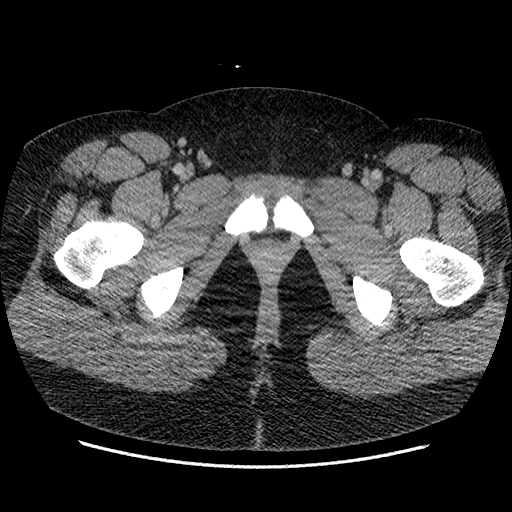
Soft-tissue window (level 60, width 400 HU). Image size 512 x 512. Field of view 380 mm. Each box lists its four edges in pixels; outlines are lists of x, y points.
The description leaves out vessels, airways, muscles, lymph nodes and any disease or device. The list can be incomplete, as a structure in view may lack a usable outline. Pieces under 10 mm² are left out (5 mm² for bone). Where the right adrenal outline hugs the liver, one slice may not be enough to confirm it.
Pediatric CT, axial slice, female, 14 years old, IV and oral contrast given.
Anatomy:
Right proximal femur: outline (90, 220) (126, 222) (133, 225) (142, 234) (144, 240) (140, 249) (132, 257) (106, 268) (97, 282) (89, 288) (83, 288) (72, 282) (58, 268) (54, 257) (66, 236)
Left proximal femur: outline (411, 238) (422, 238) (445, 244) (472, 257) (481, 267) (483, 275) (481, 285) (459, 305) (438, 304) (432, 297) (428, 285) (400, 258) (400, 248)
Other bones: left=141, top=267, right=183, bottom=317; left=225, top=195, right=267, bottom=235; left=273, top=196, right=313, bottom=237; left=353, top=276, right=392, bottom=326
Skin surface: outline (245, 86) (326, 94) (361, 106) (392, 125) (414, 118) (453, 122) (471, 128) (483, 140) (510, 217) (510, 294) (493, 350) (479, 379) (461, 407) (447, 419) (392, 439) (334, 451) (196, 451) (145, 443) (83, 425) (56, 412) (36, 386) (12, 333) (1, 293) (0, 272) (1, 218) (14, 173) (27, 144) (46, 130) (83, 116) (116, 110) (153, 112) (207, 92)